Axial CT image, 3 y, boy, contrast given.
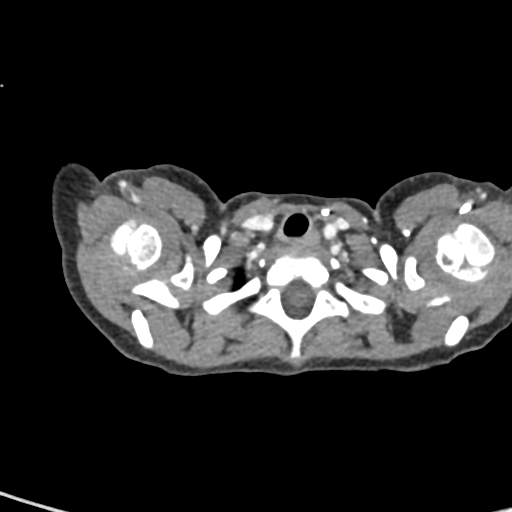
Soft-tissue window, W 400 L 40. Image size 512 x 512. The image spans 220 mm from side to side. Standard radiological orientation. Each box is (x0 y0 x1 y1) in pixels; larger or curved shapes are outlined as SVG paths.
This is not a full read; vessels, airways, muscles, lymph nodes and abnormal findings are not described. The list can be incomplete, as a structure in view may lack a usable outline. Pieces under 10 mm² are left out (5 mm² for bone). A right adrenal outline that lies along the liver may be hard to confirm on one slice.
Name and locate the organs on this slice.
[{"structure": "spinal canal", "location": ["outline M296 283H301L306 286L313 295V303L310 310L306 315L301 318H295L290 316L284 310L281 302L284 290L290 285Z"]},
{"structure": "esophagus", "location": ["(286 230 320 248)"]},
{"structure": "bones", "location": ["outline M130 223H133V225L130 226L133 230H136L143 224L151 226L157 232L160 239L161 247L158 257L143 269H139L137 265L132 262L127 250L122 254H119L112 246V238L116 231L122 225Z", "(131 310 152 347)", "outline M151 280H158L163 282L170 294L176 299L178 305L176 307H170L145 295L137 294L133 291V289L136 286Z", "(171 258 193 289)", "(203 236 220 265)", "outline M254 278H257L259 280V288L255 293L237 299L216 314H211L204 308V302L222 293L236 292Z", "(207 267 226 283)", "outline M272 288L279 291L282 309L284 313L293 320H302L311 313L317 295L322 290L326 291L339 302L344 303L348 313L345 316L332 315L318 320L301 336L298 348L299 354L292 356L294 342L290 334L269 317L252 310L260 299Z", "outline M285 256L297 259L308 257L315 258L328 273L326 281L315 287L301 275H298L283 285H271L267 281V274L276 261L279 258Z", "outline M338 283L342 284L346 288L354 292L371 296L380 300L384 304L383 309L379 313H366L356 309L338 292L336 287Z", "(363 268 387 285)", "(380 245 397 278)", "(405 257 424 290)", "(430 296 448 304)", "outline M462 224H469L479 230L493 248L492 258L486 264L479 267L485 274L480 279L474 281L461 279L445 271L436 259L438 240L445 235H453Z", "(445 316 468 344)"]},
{"structure": "skin surface", "location": ["outline M156 165L188 170L227 195L267 192L370 199L406 178L432 172L510 186V328L481 347L445 364L408 372L180 375L136 361L119 351L86 317L72 297L62 268L51 195L57 176L69 166L107 173Z"]}]